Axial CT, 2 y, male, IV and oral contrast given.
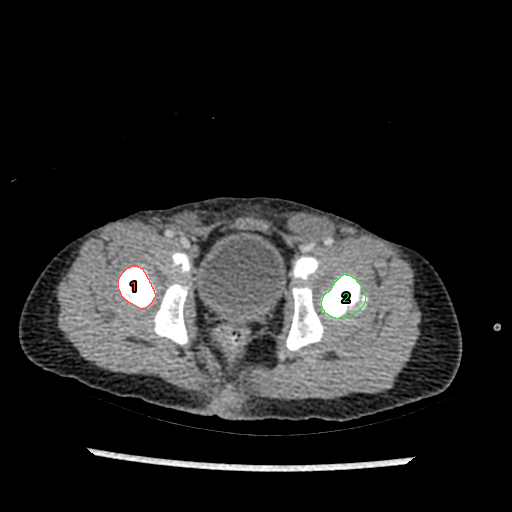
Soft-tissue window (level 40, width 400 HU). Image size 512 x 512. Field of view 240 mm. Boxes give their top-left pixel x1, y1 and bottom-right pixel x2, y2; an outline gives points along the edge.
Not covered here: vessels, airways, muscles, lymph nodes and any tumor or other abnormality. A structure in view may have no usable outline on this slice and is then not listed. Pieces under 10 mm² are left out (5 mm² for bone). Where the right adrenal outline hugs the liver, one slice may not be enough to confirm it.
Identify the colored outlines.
1: right femoral head
2: left femoral head
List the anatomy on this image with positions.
| Label | Position |
|---|---|
| Urinary bladder | outline [238, 233, 253, 234, 270, 243, 278, 252, 284, 268, 283, 287, 274, 305, 262, 316, 247, 321, 215, 313, 202, 300, 196, 287, 199, 265, 211, 246, 220, 238] |
| Rectum | x1=209 y1=322 x2=252 y2=369 |
| Right femoral head | x1=118 y1=266 x2=155 y2=308 |
| Left femoral head | x1=321 y1=274 x2=365 y2=318 |
| Other bones | x1=155 y1=284 x2=187 y2=343; x1=173 y1=253 x2=189 y2=270; x1=287 y1=288 x2=323 y2=350; x1=294 y1=258 x2=317 y2=278 |
| Outer skin contour | outline [221, 197, 269, 197, 305, 204, 354, 222, 423, 257, 447, 290, 461, 334, 459, 365, 447, 387, 427, 399, 350, 421, 232, 422, 181, 413, 105, 393, 50, 373, 27, 356, 19, 337, 22, 309, 41, 272, 64, 247, 95, 228, 137, 212] |